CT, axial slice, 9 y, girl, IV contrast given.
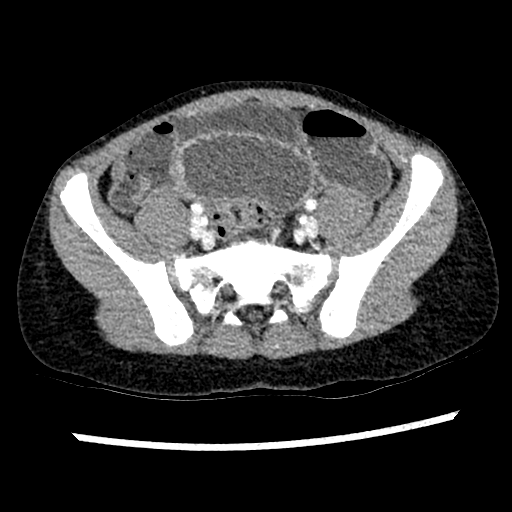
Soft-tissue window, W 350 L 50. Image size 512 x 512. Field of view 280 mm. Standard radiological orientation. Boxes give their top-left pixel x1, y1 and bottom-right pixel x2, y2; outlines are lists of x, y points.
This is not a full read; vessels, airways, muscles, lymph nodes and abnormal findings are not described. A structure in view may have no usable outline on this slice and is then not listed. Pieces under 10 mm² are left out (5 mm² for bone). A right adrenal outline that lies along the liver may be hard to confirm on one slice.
Structures:
- Small bowel: outline [315, 107, 347, 114, 373, 134, 393, 169, 392, 182, 380, 199, 325, 183, 281, 217, 251, 197, 189, 199, 172, 179, 164, 179, 149, 191, 131, 215, 118, 213, 108, 201, 112, 162, 139, 134, 159, 120, 169, 118, 172, 121, 174, 142, 178, 146, 206, 134, 237, 133, 271, 140, 304, 155, 306, 146, 301, 125, 306, 114]
- Bladder: outline [245, 101, 267, 101, 305, 108, 305, 114, 299, 124, 304, 152, 276, 139, 237, 131, 211, 131, 177, 143, 174, 115, 209, 111]
- Large bowel: x1=204 y1=200 x2=275 y2=241
- Bone: outline [79, 173, 87, 178, 93, 210, 113, 242, 135, 260, 148, 264, 161, 262, 165, 266, 171, 289, 183, 305, 192, 325, 192, 333, 182, 343, 169, 345, 156, 334, 150, 312, 130, 279, 67, 211, 60, 194, 67, 182]; outline [250, 241, 329, 257, 331, 270, 327, 281, 308, 301, 305, 312, 295, 311, 290, 287, 279, 280, 272, 285, 266, 303, 240, 303, 240, 295, 230, 283, 225, 283, 217, 290, 211, 308, 205, 313, 197, 308, 190, 293, 180, 286, 174, 266, 177, 258, 203, 256]; x1=225 y1=313 x2=239 y2=324; x1=271 y1=310 x2=286 y2=321; outline [417, 154, 435, 163, 442, 174, 441, 184, 425, 211, 381, 261, 360, 300, 353, 330, 344, 337, 331, 335, 322, 328, 320, 313, 339, 277, 340, 259, 375, 248, 393, 230, 408, 197, 412, 158]
- Body surface (skin): outline [238, 80, 295, 81, 335, 90, 422, 134, 444, 152, 483, 219, 497, 268, 497, 311, 488, 331, 478, 342, 440, 363, 391, 380, 343, 382, 313, 390, 250, 390, 197, 397, 149, 395, 109, 387, 55, 371, 34, 356, 20, 329, 17, 280, 28, 233, 55, 173, 78, 150, 163, 100, 199, 86]